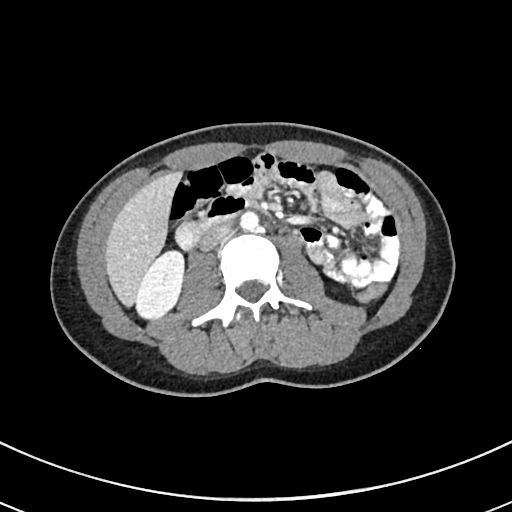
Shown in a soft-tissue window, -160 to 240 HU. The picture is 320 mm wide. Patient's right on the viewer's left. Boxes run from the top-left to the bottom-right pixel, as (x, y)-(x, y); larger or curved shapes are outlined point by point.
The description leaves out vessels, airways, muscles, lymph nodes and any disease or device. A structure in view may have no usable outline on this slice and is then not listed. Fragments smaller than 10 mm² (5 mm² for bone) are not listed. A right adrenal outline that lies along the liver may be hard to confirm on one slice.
Axial CT image, female, 16 years old, contrast given.
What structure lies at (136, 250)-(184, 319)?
Right kidney.
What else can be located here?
- Spinal canal: (235, 280)-(266, 302)
- Liver: outline (173, 172) (182, 174) (173, 191) (164, 243) (144, 272) (134, 303) (126, 307) (116, 295) (108, 277) (106, 245) (110, 231) (118, 214) (135, 193) (152, 181); about 21.1 cm² on this slice
- Duodenum: outline (225, 195) (243, 196) (256, 200) (260, 204) (260, 207) (268, 212) (271, 217) (256, 207) (247, 207) (234, 219) (221, 221) (211, 226) (192, 248) (188, 250) (182, 249) (175, 238) (177, 228) (185, 222) (200, 219) (204, 215) (209, 204) (215, 198); about 7.2 cm² on this slice
- Small intestine: outline (265, 151) (273, 152) (280, 160) (301, 162) (316, 172) (331, 172) (344, 167) (366, 182) (391, 211) (397, 224) (398, 260) (388, 282) (376, 280) (363, 287) (345, 284) (323, 272) (322, 269) (331, 261) (329, 257) (318, 265) (310, 259) (299, 232) (302, 226) (313, 226) (336, 237) (357, 254) (375, 256) (381, 240) (378, 233) (366, 238) (360, 226) (346, 228) (329, 219) (316, 210) (298, 189) (283, 182) (270, 183) (260, 200) (223, 192) (225, 186) (239, 184) (249, 178) (254, 172) (253, 158); about 38.0 cm² on this slice
- Large intestine: outline (232, 156) (248, 157) (253, 166) (251, 175) (241, 182) (225, 184) (220, 195) (209, 200) (193, 215) (192, 219) (182, 221) (170, 232) (168, 230) (169, 215) (178, 183) (186, 179) (188, 171) (210, 166); (356, 282)-(388, 304); about 13.1 cm² on this slice
- Left kidney: (330, 284)-(341, 295)
- Skeleton: outline (248, 234) (267, 239) (275, 248) (278, 256) (275, 283) (280, 292) (287, 298) (309, 304) (311, 308) (279, 300) (276, 309) (266, 301) (259, 307) (259, 318) (256, 320) (251, 308) (238, 304) (233, 317) (226, 325) (220, 318) (208, 319) (193, 325) (194, 319) (217, 306) (224, 296) (226, 285) (220, 268) (221, 250) (230, 240) with a hole (248, 279) (258, 279) (270, 284) (270, 288) (255, 303) (246, 301) (234, 290) (236, 286)
- Outer skin contour: outline (240, 122) (306, 124) (363, 140) (405, 164) (437, 200) (453, 246) (453, 284) (447, 303) (430, 331) (391, 366) (369, 377) (333, 387) (258, 383) (220, 395) (183, 397) (149, 391) (119, 379) (86, 356) (62, 329) (52, 304) (50, 270) (60, 232) (82, 197) (106, 173) (143, 148) (190, 130)